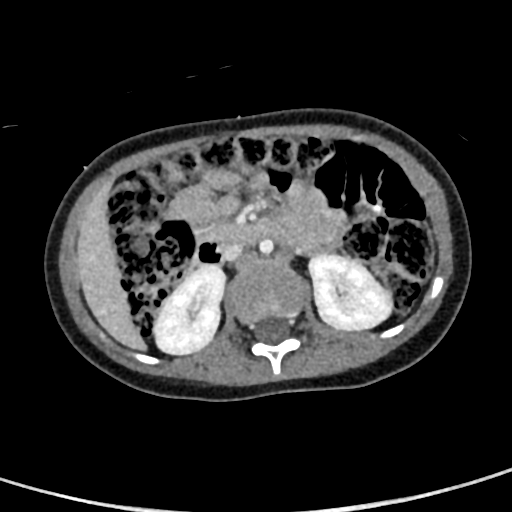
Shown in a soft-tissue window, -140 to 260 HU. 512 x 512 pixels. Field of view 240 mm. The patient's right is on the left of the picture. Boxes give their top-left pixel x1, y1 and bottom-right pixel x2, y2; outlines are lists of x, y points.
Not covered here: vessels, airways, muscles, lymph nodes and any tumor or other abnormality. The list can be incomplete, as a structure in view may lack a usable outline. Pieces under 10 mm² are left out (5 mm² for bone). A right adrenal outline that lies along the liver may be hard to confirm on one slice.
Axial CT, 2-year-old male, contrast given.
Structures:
Vertebral canal: outline [269, 316, 278, 317, 284, 320, 288, 324, 290, 330, 287, 338, 278, 345, 274, 346, 260, 342, 255, 335, 256, 325, 263, 318]. Liver at outline [108, 180, 111, 181, 102, 202, 105, 236, 127, 320, 144, 350, 121, 343, 98, 321, 84, 295, 78, 270, 77, 248, 82, 220, 92, 198]. Pancreas: outline [262, 218, 265, 220, 265, 226, 263, 232, 255, 240, 224, 241, 220, 239, 220, 231, 223, 226, 228, 222, 244, 226, 253, 224]. Duodenum: outline [219, 226, 218, 238, 221, 242, 227, 243, 223, 250, 222, 264, 220, 266, 212, 263, 198, 264, 195, 259, 198, 236, 206, 231]. Small bowel: outline [213, 167, 224, 168, 245, 178, 261, 167, 268, 167, 309, 180, 322, 193, 328, 208, 340, 210, 345, 215, 335, 245, 336, 253, 308, 257, 264, 237, 266, 216, 273, 203, 272, 196, 264, 189, 250, 191, 232, 215, 195, 228, 187, 218, 173, 214, 171, 202, 176, 192, 199, 182, 207, 169]. The large bowel is at outline [242, 135, 362, 139, 386, 151, 402, 165, 427, 205, 435, 250, 434, 273, 405, 317, 392, 309, 389, 295, 373, 276, 339, 251, 338, 241, 346, 214, 341, 209, 328, 207, 324, 194, 309, 179, 293, 171, 267, 165, 248, 176, 226, 167, 212, 166, 203, 172, 199, 180, 177, 190, 169, 203, 171, 214, 185, 219, 195, 236, 193, 259, 196, 268, 162, 305, 155, 319, 153, 338, 144, 341, 138, 336, 128, 319, 104, 222, 103, 206, 112, 184, 124, 172, 150, 160, 216, 138]. The right kidney is at outline [205, 264, 218, 267, 226, 277, 219, 302, 220, 318, 215, 334, 208, 344, 193, 353, 165, 353, 155, 342, 155, 327, 160, 312, 176, 289]. Left kidney: outline [324, 254, 338, 255, 356, 263, 385, 292, 391, 311, 383, 321, 368, 329, 345, 330, 326, 323, 320, 317, 309, 263, 315, 256]. The bone is at x1=136 y1=354 x2=157 y2=363; outline [287, 339, 295, 339, 299, 342, 299, 345, 295, 349, 287, 351, 281, 357, 279, 364, 280, 370, 277, 374, 274, 373, 272, 364, 265, 355, 256, 355, 252, 351, 252, 347, 257, 343, 276, 346]; x1=382 y1=325 x2=403 y2=337; x1=431 y1=277 x2=442 y2=297. The body surface (skin) is at outline [288, 108, 341, 108, 374, 116, 415, 138, 445, 169, 463, 204, 471, 240, 467, 290, 447, 332, 424, 357, 406, 369, 351, 389, 307, 390, 239, 401, 196, 401, 146, 393, 101, 371, 68, 340, 54, 314, 46, 289, 46, 240, 54, 215, 70, 185, 101, 152, 136, 134, 174, 124].